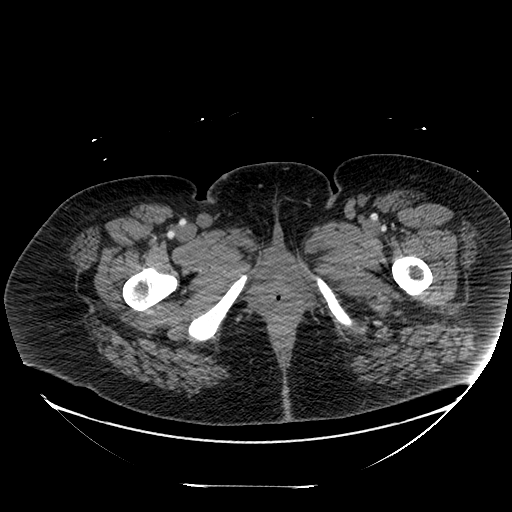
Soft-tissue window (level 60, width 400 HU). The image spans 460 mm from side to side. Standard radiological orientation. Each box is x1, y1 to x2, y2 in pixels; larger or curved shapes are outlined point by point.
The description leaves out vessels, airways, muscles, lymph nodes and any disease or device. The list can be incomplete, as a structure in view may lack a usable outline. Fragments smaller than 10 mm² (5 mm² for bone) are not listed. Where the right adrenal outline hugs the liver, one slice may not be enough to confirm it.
Transverse CT slice, girl, 15 years old, IV contrast given.
Structures:
[{"structure": "upper right femur", "location": ["outline [151, 267, 163, 276, 173, 276, 176, 280, 176, 286, 167, 295, 152, 305, 141, 310, 135, 310, 131, 308, 123, 299, 123, 286, 129, 278]"]},
{"structure": "upper left femur", "location": ["outline [404, 256, 415, 257, 420, 259, 429, 268, 432, 276, 432, 281, 430, 284, 420, 292, 413, 295, 406, 291, 397, 282, 392, 274, 392, 267, 394, 262, 397, 259]"]},
{"structure": "remaining bones", "location": ["outline [242, 276, 246, 277, 244, 284, 220, 321, 213, 335, 203, 340, 197, 339, 192, 336, 188, 330, 193, 320, 206, 313, 217, 304, 231, 286]", "outline [319, 278, 325, 283, 334, 295, 339, 306, 349, 318, 349, 324, 341, 322, 331, 311, 328, 302, 318, 285, 317, 279]"]},
{"structure": "body surface (skin)", "location": ["outline [367, 154, 402, 154, 454, 168, 479, 184, 508, 216, 511, 225, 510, 293, 492, 355, 477, 379, 466, 389, 441, 391, 394, 407, 342, 419, 202, 427, 129, 411, 86, 389, 34, 369, 21, 357, 5, 307, 5, 286, 16, 261, 39, 228, 77, 192, 120, 178, 168, 174, 189, 180, 202, 193, 227, 172, 264, 162, 306, 164, 328, 175, 331, 182, 330, 175, 339, 165]"]}]